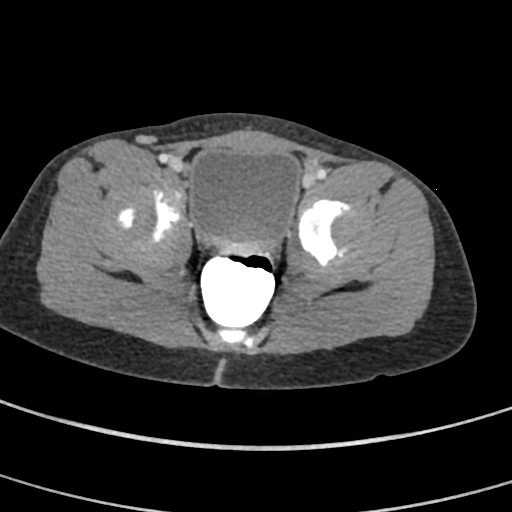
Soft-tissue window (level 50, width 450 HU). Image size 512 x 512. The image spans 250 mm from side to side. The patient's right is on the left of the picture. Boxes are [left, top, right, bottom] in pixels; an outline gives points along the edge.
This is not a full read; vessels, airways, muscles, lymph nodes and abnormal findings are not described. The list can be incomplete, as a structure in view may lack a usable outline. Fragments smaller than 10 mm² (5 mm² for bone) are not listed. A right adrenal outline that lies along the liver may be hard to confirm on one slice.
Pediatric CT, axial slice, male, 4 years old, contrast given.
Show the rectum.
Outline 227,251 266,253 273,264 274,285 271,299 261,315 245,327 219,324 209,315 203,301 202,268 215,254.
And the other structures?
- Right femoral head: [118, 208, 133, 229]
- Urinary bladder: outline 207,149 280,152 297,160 299,175 295,204 289,226 281,239 258,247 239,247 210,241 198,234 191,211 190,177 196,156
- Other bones: outline 157,193 161,194 161,199 178,215 177,219 163,232 161,237 157,240 154,238 154,233 158,221 158,215 156,210; [221, 330, 251, 345]; [300, 200, 347, 264]
- Skin surface: outline 215,112 248,112 297,122 376,152 422,181 447,210 473,279 476,315 463,346 452,356 430,367 379,378 355,387 290,393 243,393 172,387 103,373 58,358 2,332 1,229 46,164 65,149 101,134